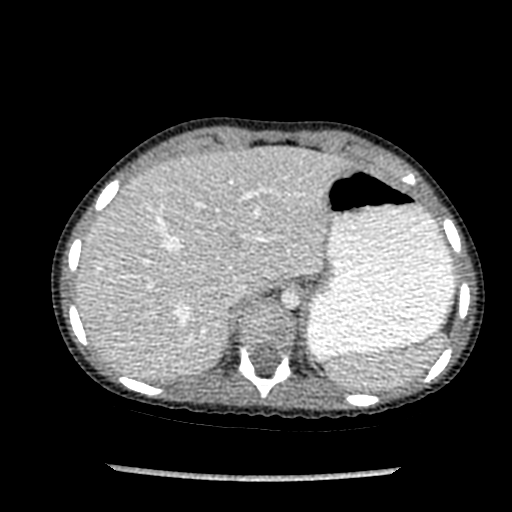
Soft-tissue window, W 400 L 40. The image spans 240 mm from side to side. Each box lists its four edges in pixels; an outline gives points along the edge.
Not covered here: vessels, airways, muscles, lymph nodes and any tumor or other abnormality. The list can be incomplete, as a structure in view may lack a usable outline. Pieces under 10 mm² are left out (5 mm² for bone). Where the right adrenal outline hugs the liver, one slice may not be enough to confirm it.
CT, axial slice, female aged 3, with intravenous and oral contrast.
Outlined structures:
Vertebral canal: outline (260, 341) (267, 341) (271, 343) (278, 349) (281, 354) (278, 363) (267, 373) (261, 373) (254, 366) (248, 357) (250, 349). Liver: outline (258, 146) (316, 150) (359, 163) (357, 167) (337, 172) (323, 188) (326, 226) (322, 267) (305, 277) (266, 285) (246, 294) (237, 303) (235, 323) (222, 356) (203, 372) (180, 381) (151, 382) (116, 371) (90, 345) (77, 308) (75, 277) (87, 231) (127, 181) (159, 160) (200, 150); area 95.2 cm². The spleen is at outline (444, 335) (447, 337) (447, 342) (429, 368) (418, 374) (405, 387) (392, 393) (369, 393) (347, 389) (334, 382) (324, 370) (324, 365) (335, 358) (361, 354) (390, 354); area 8.6 cm². Stomach: outline (364, 165) (414, 192) (431, 210) (459, 269) (457, 291) (447, 320) (432, 335) (396, 350) (343, 353) (316, 363) (305, 350) (301, 321) (308, 290) (326, 267) (330, 222) (326, 191) (335, 177); area 48.3 cm². Bone at left=68, top=240, right=81, bottom=269; left=69, top=307, right=86, bottom=344; left=96, top=181, right=118, bottom=209; left=120, top=377, right=160, bottom=395; outline (243, 350) (247, 353) (247, 357) (253, 366) (253, 373) (256, 377) (260, 379) (271, 379) (275, 375) (278, 366) (285, 358) (288, 362) (290, 372) (289, 375) (282, 381) (275, 383) (263, 397) (257, 386) (246, 377) (239, 369); left=347, top=394, right=377, bottom=406; left=403, top=174, right=414, bottom=183; left=425, top=349, right=450, bottom=381; left=443, top=219, right=460, bottom=251; left=459, top=284, right=469, bottom=317. Body surface (skin) at outline (207, 117) (318, 120) (352, 125) (396, 145) (430, 174) (469, 232) (479, 258) (484, 285) (484, 308) (477, 338) (466, 361) (447, 384) (415, 402) (380, 413) (335, 419) (288, 419) (203, 414) (147, 405) (109, 391) (82, 369) (62, 337) (52, 302) (52, 263) (62, 231) (91, 187) (124, 155) (167, 128).